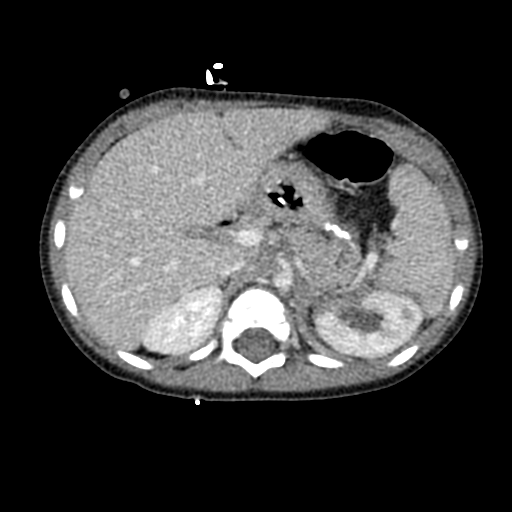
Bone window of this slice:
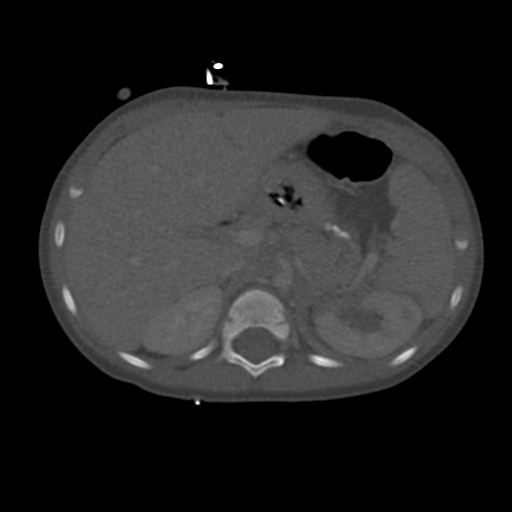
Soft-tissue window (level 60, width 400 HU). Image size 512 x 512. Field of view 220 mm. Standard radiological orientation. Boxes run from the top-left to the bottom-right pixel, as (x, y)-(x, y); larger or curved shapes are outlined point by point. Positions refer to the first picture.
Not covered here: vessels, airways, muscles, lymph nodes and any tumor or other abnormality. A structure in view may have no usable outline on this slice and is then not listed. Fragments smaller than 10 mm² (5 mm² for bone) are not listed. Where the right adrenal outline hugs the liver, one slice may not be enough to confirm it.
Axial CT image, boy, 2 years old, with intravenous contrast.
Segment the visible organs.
- Liver: outline (252, 108) (304, 109) (327, 116) (332, 121) (268, 160) (238, 206) (204, 225) (190, 226) (186, 230) (191, 237) (243, 247) (260, 246) (260, 250) (224, 277) (191, 287) (157, 308) (143, 324) (139, 345) (135, 349) (127, 350) (104, 343) (84, 319) (65, 268) (68, 224) (95, 166) (120, 139) (162, 118) (194, 111); (250, 217)-(271, 228); 62.2 cm²
- Right kidney: outline (209, 284) (217, 285) (223, 294) (223, 299) (215, 325) (199, 347) (178, 355) (168, 355) (151, 351) (143, 345) (144, 327) (158, 310) (187, 292); 7.2 cm²
- Duodenum: outline (239, 208) (249, 216) (249, 220) (240, 228) (223, 235) (216, 232) (210, 226) (210, 224) (220, 216); 1.2 cm²
- Spinal canal: (238, 327)-(274, 360)
- Stomach: outline (276, 158) (288, 158) (306, 164) (328, 187) (337, 206) (336, 220) (329, 228) (317, 229) (276, 221) (244, 210) (244, 205) (264, 169); 8.6 cm²
- Pancreas: outline (283, 225) (306, 228) (322, 233) (325, 236) (327, 249) (332, 259) (339, 266) (345, 268) (360, 264) (360, 270) (349, 283) (342, 287) (329, 289) (319, 285) (311, 278) (304, 264) (293, 252) (282, 235) (280, 228); 4.5 cm²
- Large intestine: outline (348, 126) (383, 138) (396, 151) (395, 160) (385, 176) (377, 183) (359, 187) (357, 193) (334, 189) (314, 166) (289, 154) (291, 147) (310, 136) (326, 129); 8.6 cm²
- Left kidney: outline (367, 292) (397, 292) (411, 296) (421, 309) (420, 324) (405, 343) (382, 357) (364, 358) (334, 350) (318, 334) (314, 322) (316, 313) (322, 308) (328, 308) (341, 315) (350, 326) (365, 332) (376, 332) (383, 317) (374, 311) (360, 308) (356, 302); 8.4 cm²
- Spleen: outline (401, 162) (416, 165) (436, 185) (443, 196) (451, 224) (453, 280) (441, 311) (429, 319) (413, 293) (374, 285) (398, 211) (388, 200) (390, 174); 15.2 cm²
- Bones: (54, 221)-(65, 247); (62, 284)-(76, 315); (69, 186)-(83, 198); (118, 351)-(151, 369); (190, 340)-(215, 360); outline (250, 289) (264, 290) (273, 295) (282, 304) (283, 315) (289, 325) (289, 333) (285, 340) (277, 338) (264, 327) (247, 327) (231, 340) (231, 348) (254, 364) (258, 364) (273, 355) (283, 354) (284, 362) (280, 366) (268, 368) (255, 377) (240, 365) (219, 358) (223, 350) (223, 323) (231, 320) (228, 317) (228, 312) (234, 301); (309, 354)-(342, 367); (389, 346)-(417, 365); (450, 285)-(463, 309); (455, 239)-(467, 249)
- Skin surface: outline (174, 87) (370, 100) (400, 112) (433, 135) (452, 156) (469, 188) (482, 238) (479, 288) (465, 322) (451, 341) (417, 371) (388, 387) (346, 397) (303, 401) (183, 399) (116, 378) (88, 359) (56, 317) (42, 278) (39, 238) (48, 198) (67, 160) (98, 124) (144, 95)